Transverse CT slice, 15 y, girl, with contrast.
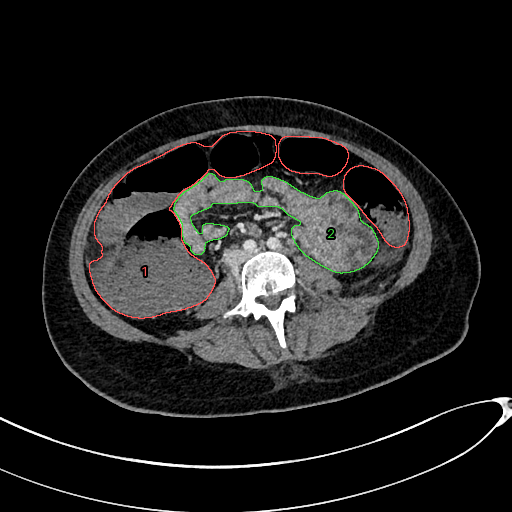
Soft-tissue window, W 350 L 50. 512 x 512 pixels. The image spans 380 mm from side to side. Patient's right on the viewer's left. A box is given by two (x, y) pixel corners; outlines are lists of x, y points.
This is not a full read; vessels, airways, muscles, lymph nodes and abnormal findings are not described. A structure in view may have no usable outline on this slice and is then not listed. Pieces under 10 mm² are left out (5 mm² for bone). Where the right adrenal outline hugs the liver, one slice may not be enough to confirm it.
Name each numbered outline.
1: large intestine
2: small intestine
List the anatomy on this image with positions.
- Large intestine: outline (236, 131) (271, 135) (276, 145) (273, 161) (236, 177) (224, 177) (209, 169) (183, 190) (169, 208) (179, 221) (185, 247) (208, 266) (215, 278) (207, 298) (185, 309) (144, 318) (127, 316) (112, 309) (95, 290) (89, 272) (89, 263) (102, 255) (102, 247) (94, 235) (94, 221) (111, 189) (133, 168) (177, 146) (190, 142) (211, 146) (222, 135); (278, 136)-(348, 176); outline (358, 165) (379, 170) (401, 193) (407, 207) (409, 220) (409, 231) (404, 245) (399, 247) (389, 245) (377, 228) (345, 193) (343, 189) (344, 175) (350, 168)
- Small intestine: outline (208, 173) (220, 181) (246, 180) (255, 191) (262, 189) (261, 180) (266, 176) (283, 180) (316, 198) (329, 191) (340, 191) (357, 208) (360, 219) (372, 228) (378, 241) (377, 251) (359, 269) (342, 273) (332, 271) (306, 256) (296, 245) (291, 228) (300, 223) (298, 220) (277, 206) (238, 202) (213, 203) (190, 217) (199, 233) (205, 223) (229, 228) (225, 236) (206, 242) (201, 254) (194, 254) (183, 240) (182, 224) (173, 207) (184, 191)
- Bones: outline (264, 252) (276, 252) (283, 255) (291, 264) (295, 276) (295, 280) (290, 287) (276, 292) (269, 290) (266, 294) (257, 295) (254, 298) (256, 303) (273, 311) (280, 306) (284, 299) (290, 296) (294, 297) (295, 309) (292, 312) (286, 310) (283, 313) (284, 347) (280, 345) (275, 330) (266, 315) (262, 314) (256, 319) (251, 312) (245, 316) (240, 313) (228, 314) (242, 299) (241, 275) (244, 265) (254, 256)
- Skin surface: outline (242, 96) (292, 98) (344, 112) (398, 142) (441, 182) (465, 218) (479, 254) (479, 282) (469, 312) (467, 331) (461, 342) (444, 356) (394, 381) (338, 401) (288, 411) (223, 417) (175, 417) (126, 409) (99, 395) (74, 375) (56, 352) (48, 334) (42, 305) (42, 278) (46, 245) (54, 219) (83, 169) (129, 129) (179, 106)